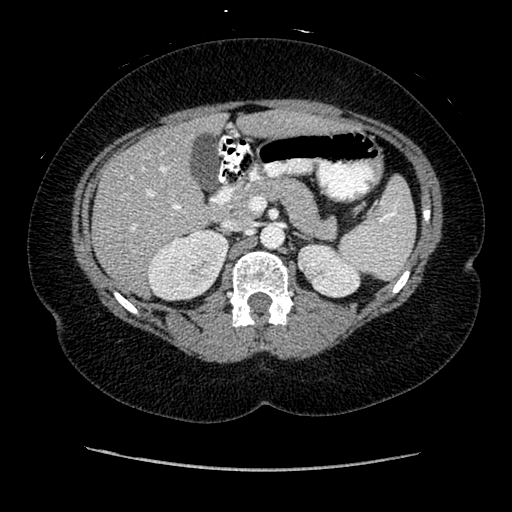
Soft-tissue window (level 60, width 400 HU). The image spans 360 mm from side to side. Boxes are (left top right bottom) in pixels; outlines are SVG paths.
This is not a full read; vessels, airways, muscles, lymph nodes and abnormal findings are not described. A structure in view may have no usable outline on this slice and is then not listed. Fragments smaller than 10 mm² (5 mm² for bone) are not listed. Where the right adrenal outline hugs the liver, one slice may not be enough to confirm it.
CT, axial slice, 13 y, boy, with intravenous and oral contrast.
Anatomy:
| Structure | Location |
|---|---|
| Liver | outline M217 113L227 114L221 131L218 134L209 129L198 131L191 138L187 152V172L203 196L209 221L203 227L168 240L153 253L146 270L151 296L144 298L116 282L96 255L91 222L98 185L108 165L129 147L176 124Z; (236 110 361 137) |
| Right kidney | outline M199 230H212L227 240V253L215 280L206 290L190 298L169 300L155 295L148 282L149 264L154 254L165 244Z |
| Gallbladder | (189 131 218 190) |
| Duodenum | outline M241 181H243V185L236 189L230 196L227 204L225 217L217 222L212 221L211 213L208 208V200L211 195L222 187L230 186Z; (248 161 264 181) |
| Right adrenal | (215 227 231 234) |
| Large bowel | (219 122 253 184) |
| Pancreas | outline M283 178L297 180L309 190L321 220L324 221L329 215L335 217L336 237L334 240L314 237L299 230L290 220L280 201H271L259 194L252 195L247 201L249 209L256 214L253 219L231 220L228 218V209L233 194L247 183Z |
| Vertebral canal | (248 292 270 310) |
| Stomach | outline M347 130H358L369 136L378 146L383 162L378 184L365 196L353 201L342 202L327 197L313 172L271 178L263 171L256 154L260 143L273 138Z |
| Left adrenal | (292 231 310 239) |
| Left kidney | (298 244 360 297) |
| Spleen | outline M394 174L400 175L408 187L415 216V236L402 268L391 279L383 280L359 270L347 261L339 252V243L377 208Z |
| Bone | outline M116 292L127 300L137 311L135 313L123 306L116 298Z; outline M251 252L271 254L277 257L286 269L287 291L291 293L288 295L292 304L285 315L284 324H274L269 321L271 315L269 307L272 299L265 292L256 291L250 294L247 299L250 309L248 313L253 323L245 326L233 325L235 323L232 313L234 306L230 301L232 297L229 294L234 292L233 270L238 261Z; (392 271 409 292); (424 210 429 219) |
| Body surface (skin) | outline M254 37L307 40L362 60L400 83L439 122L469 164L483 203L484 234L475 261L480 281L479 306L467 338L447 363L424 382L390 399L336 415H299L266 406L217 423L178 421L134 409L110 397L87 380L65 356L52 317L36 294L30 277L27 253L30 214L42 178L56 151L87 110L124 74L149 59L178 48L223 38Z |